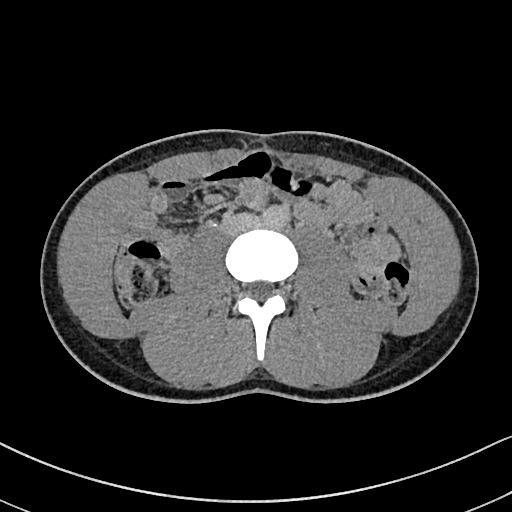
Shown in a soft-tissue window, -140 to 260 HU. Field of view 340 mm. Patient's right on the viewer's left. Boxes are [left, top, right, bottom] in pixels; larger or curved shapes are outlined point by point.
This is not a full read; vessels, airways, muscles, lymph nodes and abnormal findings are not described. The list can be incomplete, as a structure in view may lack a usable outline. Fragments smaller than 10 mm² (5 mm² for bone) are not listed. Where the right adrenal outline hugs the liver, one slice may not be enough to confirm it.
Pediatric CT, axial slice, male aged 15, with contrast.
Structures:
[{"structure": "large bowel", "location": ["outline 140,238 148,239 159,246 162,254 162,269 154,297 147,303 128,309 122,305 118,298 113,270 120,247 129,240", "[381, 258, 410, 305]"]},
{"structure": "small bowel", "location": ["outline 258,149 268,152 279,166 303,173 323,184 329,185 341,178 361,192 373,206 400,250 399,256 388,257 380,264 381,291 376,298 354,289 348,265 337,249 315,229 297,219 288,205 275,196 268,198 226,186 208,186 181,203 169,203 157,222 169,230 188,235 186,246 170,260 166,259 159,243 150,237 122,239 133,217 143,210 163,181 199,178", "[202, 194, 223, 204]"]},
{"structure": "bone", "location": ["outline 254,229 267,229 280,233 293,245 297,254 297,265 291,274 284,279 277,281 259,279 243,282 230,273 225,261 230,246 238,236", "outline 275,295 279,295 283,299 285,308 282,312 275,314 268,324 264,355 263,358 260,360 258,359 256,352 256,336 253,322 247,314 242,313 237,308 237,304 240,300 248,297 254,300 261,307 269,298"]},
{"structure": "body surface (skin)", "location": ["outline 214,128 258,134 311,130 345,136 398,156 445,194 471,234 479,266 479,286 471,318 458,342 442,361 400,389 355,401 314,403 267,393 248,393 205,403 172,403 120,391 86,370 68,352 48,319 40,288 44,243 60,208 86,178 116,156 161,138"]}]